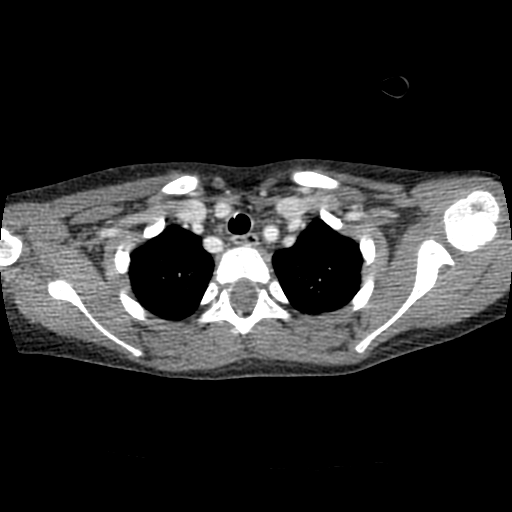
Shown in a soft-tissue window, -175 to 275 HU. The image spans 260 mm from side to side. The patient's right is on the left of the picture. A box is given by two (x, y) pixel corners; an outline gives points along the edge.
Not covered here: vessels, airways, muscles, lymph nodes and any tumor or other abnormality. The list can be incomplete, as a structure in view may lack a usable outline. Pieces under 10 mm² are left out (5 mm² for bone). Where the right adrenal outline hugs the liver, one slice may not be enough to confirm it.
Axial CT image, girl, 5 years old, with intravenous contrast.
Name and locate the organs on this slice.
[{"structure": "right lung", "location": ["outline (170, 226) (177, 226) (196, 236) (213, 263) (199, 302) (188, 315) (179, 318) (163, 317) (145, 306) (136, 294) (130, 276) (132, 255)"], "area": "14.2 cm²"},
{"structure": "spinal canal", "location": ["(231, 280)-(256, 311)"]},
{"structure": "esophagus", "location": ["(235, 234)-(257, 243)"]},
{"structure": "left lung", "location": ["outline (316, 220) (353, 241) (359, 251) (361, 264) (357, 290) (347, 302) (334, 309) (308, 312) (297, 308) (288, 299) (276, 274) (273, 257) (278, 251) (293, 246)"], "area": "14.9 cm²"},
{"structure": "bones", "location": ["(0, 229)-(22, 265)", "outline (60, 280) (67, 282) (71, 286) (79, 297) (87, 312) (107, 332) (123, 343) (138, 350) (140, 354) (135, 355) (127, 348) (102, 332) (96, 327) (84, 312) (70, 301) (58, 299) (50, 295) (48, 291) (48, 285) (52, 282)", "(114, 250)-(129, 272)", "(120, 290)-(143, 319)", "(143, 218)-(164, 237)", "(163, 176)-(196, 194)", "outline (224, 290) (228, 294) (228, 299) (234, 313) (241, 318) (246, 318) (251, 315) (257, 303) (259, 290) (265, 290) (268, 297) (284, 310) (288, 316) (286, 318) (263, 317) (254, 323) (250, 330) (244, 332) (237, 330) (235, 328) (236, 327) (227, 320) (201, 321) (200, 320) (202, 316) (212, 307) (212, 304) (218, 301) (220, 294)", "(202, 283)-(217, 303)", "(216, 248)-(269, 283)", "(269, 281)-(286, 302)", "(295, 171)-(336, 188)", "(320, 209)-(342, 228)", "(353, 276)-(373, 309)", "outline (430, 239) (437, 242) (445, 249) (454, 262) (453, 264) (442, 264) (438, 268) (437, 277) (433, 286) (410, 305) (391, 324) (377, 334) (362, 351) (358, 351) (355, 348) (356, 346) (387, 322) (405, 303) (411, 294) (416, 280) (418, 251) (423, 243)", "(360, 236)-(375, 263)", "outline (475, 191) (487, 192) (494, 198) (499, 208) (498, 218) (493, 222) (496, 232) (491, 240) (480, 244) (477, 249) (466, 251) (457, 248) (448, 241) (443, 220) (445, 211) (450, 206)"]},
{"structure": "skin surface", "location": ["outline (294, 158) (363, 162) (413, 170) (479, 170) (490, 174) (499, 183) (510, 207) (507, 211) (511, 229) (510, 302) (503, 312) (490, 323) (454, 339) (342, 375) (180, 379) (38, 355) (25, 351) (18, 344) (1, 303) (0, 275) (1, 209) (15, 194) (129, 164) (208, 162) (252, 166)"]}]